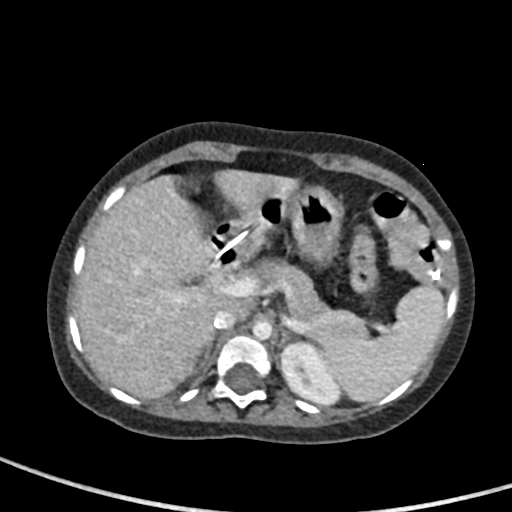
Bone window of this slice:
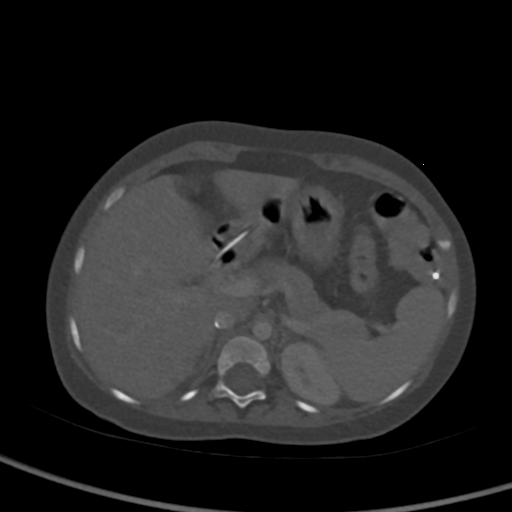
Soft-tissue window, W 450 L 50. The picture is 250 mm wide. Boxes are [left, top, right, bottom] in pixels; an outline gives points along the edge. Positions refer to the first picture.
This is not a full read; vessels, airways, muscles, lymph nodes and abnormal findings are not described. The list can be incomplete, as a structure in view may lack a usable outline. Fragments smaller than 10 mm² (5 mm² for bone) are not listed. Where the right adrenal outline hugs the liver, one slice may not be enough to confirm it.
Transverse CT slice, male, 3 years old, with contrast.
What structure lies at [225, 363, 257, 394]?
Spinal canal.
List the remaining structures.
- Liver: outline 167,175 180,176 185,198 211,224 211,233 203,247 204,259 228,273 228,280 219,289 234,297 252,297 256,306 243,319 238,319 231,310 219,310 212,320 215,332 203,349 172,367 174,382 171,388 159,397 141,399 104,382 93,371 78,327 76,295 86,250 102,220 130,192; outline 221,169 294,178 299,181 299,185 297,190 287,197 281,195 266,196 258,203 254,216 251,219 246,219 238,213 235,207 216,187 213,176 217,170
- Spleen: outline 428,286 441,293 444,313 439,335 424,364 376,400 353,399 338,381 322,351 355,346 387,335 397,321 396,308 403,298 412,290
- Stomach: outline 308,183 327,189 341,207 339,243 328,264 317,268 307,263 296,249 291,235 283,232 272,237 256,257 232,271 216,267 207,260 205,246 221,222 228,219 253,220 263,200 270,196 289,198
- Pancreas: outline 271,261 295,266 305,273 313,281 313,289 329,310 308,321 297,320 290,314 286,302 286,293 280,284 260,277 246,276 238,278 236,276 237,271 240,269 248,270; [305, 324, 368, 347]
- Small intestine: outline 383,190 402,197 431,232 445,269 447,280 445,289 422,283 410,273 390,265 386,239 368,209 371,196
- Large intestine: [349, 221, 380, 294]
- Right adrenal gland: [200, 342, 212, 368]
- Left adrenal gland: [279, 326, 288, 347]
- Right kidney: [173, 359, 195, 380]
- Left kidney: outline 296,341 307,343 323,358 339,389 339,397 335,403 321,404 301,397 293,392 286,383 282,372 281,357 284,349
- Bones: [70, 318, 81, 350]; [74, 247, 84, 273]; [104, 188, 123, 209]; [111, 388, 138, 403]; [181, 390, 197, 401]; outline 220,380 239,396 244,396 250,392 261,390 265,394 265,397 263,399 255,398 245,406 240,407 229,396 215,395 215,388; [218, 336, 269, 375]; [296, 400, 318, 413]; outline 409,380 410,383 408,386 398,396 389,401 380,403 396,388; [438, 240, 450, 249]; [447, 291, 456, 317]
- Skin surface: outline 195,122 233,122 361,138 380,144 408,160 437,190 457,220 469,247 475,279 474,311 469,335 456,366 433,397 410,418 378,435 338,443 288,444 238,438 179,440 124,429 84,407 67,390 52,354 46,315 48,279 62,235 82,200 118,160 156,134